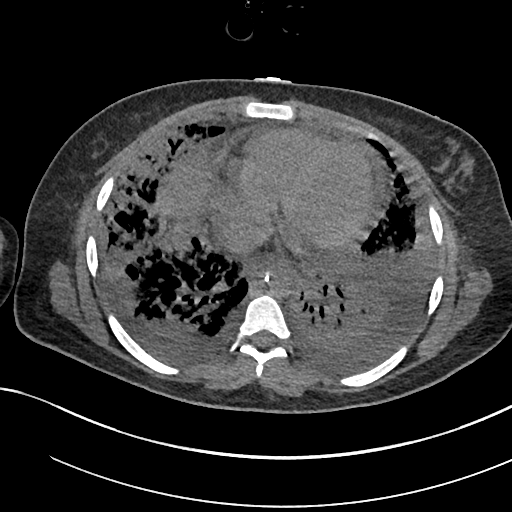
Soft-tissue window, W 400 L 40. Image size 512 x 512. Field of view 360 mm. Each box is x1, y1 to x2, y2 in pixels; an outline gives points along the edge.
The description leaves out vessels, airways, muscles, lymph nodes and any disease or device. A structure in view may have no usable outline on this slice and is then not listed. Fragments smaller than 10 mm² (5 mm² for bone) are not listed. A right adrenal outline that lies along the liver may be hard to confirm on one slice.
Axial CT, 15-year-old female.
Anatomy:
[{"structure": "spinal canal", "location": ["x1=252 y1=330 x2=275 y2=348"]},
{"structure": "right lung", "location": ["outline [241, 280, 243, 280, 247, 285, 247, 290, 245, 294, 237, 303, 230, 306, 221, 317, 222, 322, 213, 334, 208, 334, 203, 331, 201, 329, 201, 326, 204, 324, 208, 324, 212, 320, 212, 315, 214, 311, 225, 302, 225, 298, 220, 296, 223, 293, 227, 295, 229, 290]", "x1=209 y1=127 x2=221 y2=135"]},
{"structure": "left lung", "location": ["outline [392, 207, 406, 207, 409, 210, 407, 216, 409, 224, 413, 230, 413, 235, 411, 237, 405, 238, 399, 244, 397, 244, 390, 234, 386, 237, 384, 242, 379, 244, 377, 239, 370, 248, 367, 248, 365, 244, 372, 231, 377, 228, 380, 228, 384, 231, 388, 227, 388, 223, 390, 221, 388, 217, 388, 211]"]},
{"structure": "heart", "location": ["outline [258, 122, 299, 123, 333, 130, 363, 142, 378, 155, 388, 180, 387, 203, 365, 238, 349, 254, 334, 259, 246, 257, 227, 249, 213, 234, 208, 223, 212, 183, 210, 148, 224, 134]"]},
{"structure": "esophagus", "location": ["x1=257 y1=269 x2=277 y2=288"]},
{"structure": "right breast", "location": ["x1=88 y1=131 x2=109 y2=158"]},
{"structure": "left breast", "location": ["x1=433 y1=140 x2=473 y2=197"]},
{"structure": "liver", "location": ["outline [193, 156, 202, 156, 208, 163, 209, 190, 204, 215, 200, 221, 192, 225, 167, 224, 159, 208, 161, 191, 172, 176, 176, 166, 182, 160]"]},
{"structure": "skeleton", "location": ["x1=86 y1=237 x2=97 y2=274", "outline [110, 178, 112, 180, 111, 191, 103, 206, 100, 209, 98, 209, 98, 195, 103, 185]", "outline [111, 316, 117, 321, 130, 338, 148, 355, 160, 363, 170, 368, 173, 368, 177, 371, 175, 373, 162, 373, 156, 371, 130, 353, 113, 332, 109, 322]", "outline [263, 296, 268, 296, 277, 304, 283, 317, 285, 327, 289, 332, 288, 336, 279, 337, 269, 329, 262, 327, 257, 331, 242, 337, 235, 348, 231, 351, 231, 347, 238, 338, 238, 334, 240, 332, 239, 329, 246, 320, 246, 312, 248, 306, 255, 299]", "outline [243, 345, 248, 345, 258, 352, 264, 354, 279, 347, 282, 348, 286, 354, 284, 356, 274, 356, 266, 360, 261, 365, 262, 370, 261, 373, 258, 375, 256, 372, 258, 362, 253, 356, 240, 350, 240, 348]", "x1=246 y1=103 x2=291 y2=119", "outline [402, 348, 405, 348, 405, 353, 403, 357, 390, 370, 377, 379, 359, 386, 347, 385, 342, 382, 342, 380, 346, 378, 365, 373, 377, 367]", "x1=366 y1=132 x2=378 y2=139", "outline [439, 277, 441, 278, 443, 285, 441, 296, 435, 308, 432, 312, 429, 313, 428, 312, 430, 308, 430, 295, 432, 292, 432, 288]", "x1=429 y1=208 x2=442 y2=242"]},
{"structure": "outer skin contour", "location": ["outline [204, 78, 313, 84, 356, 90, 412, 106, 450, 122, 472, 136, 491, 159, 503, 199, 510, 210, 510, 333, 484, 355, 430, 387, 386, 403, 327, 413, 234, 411, 183, 403, 131, 385, 27, 337, 18, 327, 12, 309, 0, 302, 1, 218, 17, 227, 24, 222, 48, 166, 62, 145, 95, 114, 143, 90]"]}]